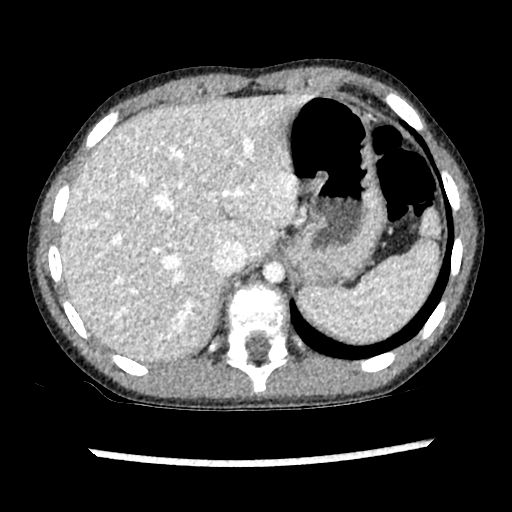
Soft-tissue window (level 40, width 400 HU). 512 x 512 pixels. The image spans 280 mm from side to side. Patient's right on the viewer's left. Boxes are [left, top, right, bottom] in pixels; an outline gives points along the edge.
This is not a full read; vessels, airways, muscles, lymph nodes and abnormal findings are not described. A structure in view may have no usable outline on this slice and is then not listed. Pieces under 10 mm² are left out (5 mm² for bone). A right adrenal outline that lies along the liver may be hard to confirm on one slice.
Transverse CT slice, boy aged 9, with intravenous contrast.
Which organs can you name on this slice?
Spinal canal, left lung, liver, spleen, stomach and large intestine.
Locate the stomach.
Outline 316,95 337,97 361,114 367,128 370,164 383,210 377,242 361,270 348,280 308,277 292,264 286,252 295,231 309,218 309,195 301,195 298,191 286,149 285,130 293,112.
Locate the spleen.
Outline 429,207 436,212 439,223 439,264 426,297 401,327 376,341 352,344 329,335 307,320 297,304 301,287 310,283 353,287 386,259 405,254 415,246 421,233 422,218.
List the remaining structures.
- Spinal canal: [244, 334, 271, 360]
- Left lung: outline 450,225 452,228 452,242 448,255 449,272 445,286 439,300 423,324 406,341 379,353 376,351 371,355 336,357 315,349 300,336 292,322 292,306 309,327 322,336 343,346 350,346 354,349 364,348 385,342 395,336 423,308 436,285 449,248 448,232
- Liver: outline 275,93 311,94 295,107 284,126 283,144 295,183 296,203 276,240 259,257 228,277 211,337 199,352 183,359 147,361 108,347 94,336 79,316 70,296 60,256 61,231 71,187 87,157 107,134 141,112 195,100
- Large intestine: outline 382,122 394,123 419,149 429,162 437,183 437,199 434,204 428,205 419,217 411,215 393,225 386,223 384,203 372,162 370,133
- Bones: [48, 247, 61, 279]; [53, 187, 69, 221]; outline 66,302 68,302 74,308 79,316 86,332 85,336 80,335 68,319 64,309 64,304; outline 113,113 117,117 112,127 94,145 89,146 87,144 87,140 91,131 101,120; [114, 356, 146, 375]; outline 258,286 273,291 278,297 282,316 279,330 284,339 286,351 283,364 270,372 265,380 265,387 261,391 254,389 251,378 244,371 229,363 228,356 229,337 232,330 230,306 234,296 240,290 with a hole 255,329 264,330 272,339 268,355 270,360 258,368 246,361 247,353 244,347 246,336; [362, 353, 393, 371]; outline 392,94 398,96 413,109 419,118 421,127 413,127 392,108 387,101 387,98; outline 441,303 445,305 443,316 433,331 428,336 425,337 423,335 424,327 432,313; outline 444,173 447,173 451,177 457,188 459,195 459,205 457,208 454,208 451,205 446,194 442,179 442,175; [451, 240, 462, 273]
- Skin surface: outline 314,58 360,62 398,79 436,121 467,167 481,204 484,237 471,297 456,330 440,351 400,387 381,397 356,403 305,409 204,411 142,405 108,391 91,379 57,343 42,318 30,284 27,265 30,223 40,193 60,156 105,100 138,80 181,68 257,68